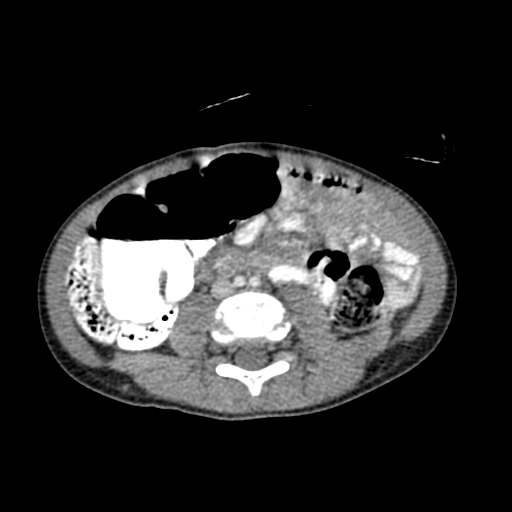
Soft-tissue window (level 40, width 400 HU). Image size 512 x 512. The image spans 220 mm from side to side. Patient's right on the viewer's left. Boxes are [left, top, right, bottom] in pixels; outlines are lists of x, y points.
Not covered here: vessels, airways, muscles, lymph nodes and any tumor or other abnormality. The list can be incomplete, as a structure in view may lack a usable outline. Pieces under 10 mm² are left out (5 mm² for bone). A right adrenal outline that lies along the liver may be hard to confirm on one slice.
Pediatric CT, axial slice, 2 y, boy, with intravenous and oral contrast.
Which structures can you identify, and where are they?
Large bowel: outline 238,151 269,152 279,157 282,190 277,203 241,222 197,260 193,288 179,305 169,332 160,343 145,349 123,350 87,337 70,311 65,278 76,246 99,212 115,195 128,188 198,159; outline 291,168 312,169 350,176 360,183 362,189 359,192 353,192 344,189 319,185 301,177 292,176 289,171; outline 361,264 372,264 376,268 384,286 384,301 380,318 375,325 360,333 345,333 333,326 331,314 346,276 354,267
Small bowel: outline 285,178 353,195 372,193 386,201 396,212 423,261 415,304 400,309 386,307 386,283 380,268 372,260 359,261 349,267 328,310 309,285 291,283 276,286 254,270 245,269 210,283 199,283 198,264 235,230 273,210 282,200
Bone: outline 244,292 267,294 280,303 284,310 283,313 290,323 288,331 281,339 272,340 264,335 236,337 230,341 221,342 213,337 210,324 220,304 225,299; outline 281,360 288,363 289,367 287,370 266,379 261,384 259,393 256,395 253,395 248,386 239,379 234,377 221,376 216,371 216,367 220,364 230,364 244,370 257,371
Body surface (skin): outline 262,145 308,148 365,168 398,186 427,212 447,243 456,274 453,312 435,348 407,372 355,399 322,411 285,417 223,420 133,405 104,396 75,380 50,351 42,332 37,305 42,261 60,226 81,204 140,166 189,149 232,151